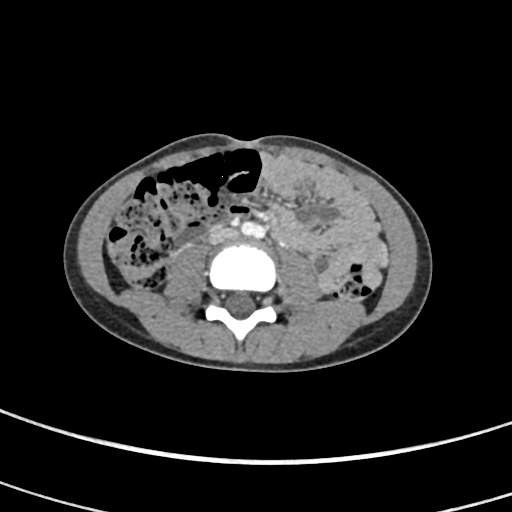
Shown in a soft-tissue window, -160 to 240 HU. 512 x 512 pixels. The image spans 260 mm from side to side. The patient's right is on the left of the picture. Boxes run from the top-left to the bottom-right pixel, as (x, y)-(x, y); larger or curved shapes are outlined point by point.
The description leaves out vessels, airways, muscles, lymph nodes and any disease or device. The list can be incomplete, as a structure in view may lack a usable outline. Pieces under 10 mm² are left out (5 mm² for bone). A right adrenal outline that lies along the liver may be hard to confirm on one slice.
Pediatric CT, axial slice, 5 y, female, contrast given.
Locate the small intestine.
Outline (234, 148) (262, 150) (308, 160) (343, 174) (365, 198) (381, 228) (388, 254) (382, 281) (375, 286) (368, 285) (364, 280) (365, 266) (356, 260) (335, 274) (332, 288) (326, 293) (320, 287) (310, 257) (274, 238) (272, 229) (278, 210) (307, 204) (331, 205) (334, 202) (332, 197) (319, 195) (316, 182) (309, 177) (304, 179) (302, 192) (292, 197) (261, 185) (255, 194) (245, 199) (252, 208) (249, 219) (244, 221) (235, 216) (228, 224) (214, 229) (204, 241) (176, 248) (176, 238) (188, 224) (195, 221) (209, 223) (223, 202) (224, 187) (230, 175) (230, 160) (224, 150) with a hole (318, 224) (328, 227) (322, 235) (312, 231).
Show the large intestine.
Outline (215, 152) (227, 156) (229, 173) (223, 184) (222, 200) (210, 220) (192, 220) (177, 234) (173, 240) (171, 269) (160, 286) (138, 289) (129, 285) (106, 249) (106, 233) (116, 212) (135, 186) (149, 174); outline (356, 262) (361, 264) (363, 267) (362, 281) (366, 286) (371, 288) (371, 294) (361, 301) (341, 301) (335, 299) (333, 296) (333, 291) (336, 276).
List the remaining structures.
Bones: outline (211, 305) (225, 309) (236, 320) (247, 319) (256, 310) (270, 307) (275, 313) (275, 319) (272, 322) (264, 320) (258, 321) (241, 339) (239, 339) (221, 320) (209, 320) (206, 317) (206, 310); outline (232, 246) (243, 246) (261, 250) (268, 256) (273, 263) (275, 273) (273, 285) (269, 289) (262, 291) (218, 288) (214, 286) (210, 279) (212, 262) (225, 248)
Skin surface: outline (200, 134) (218, 134) (243, 143) (267, 136) (306, 138) (350, 156) (388, 181) (417, 214) (431, 252) (427, 296) (409, 327) (381, 349) (351, 361) (305, 371) (258, 372) (215, 369) (171, 360) (131, 345) (93, 321) (74, 297) (64, 269) (64, 244) (75, 214) (100, 185) (118, 172) (172, 142)